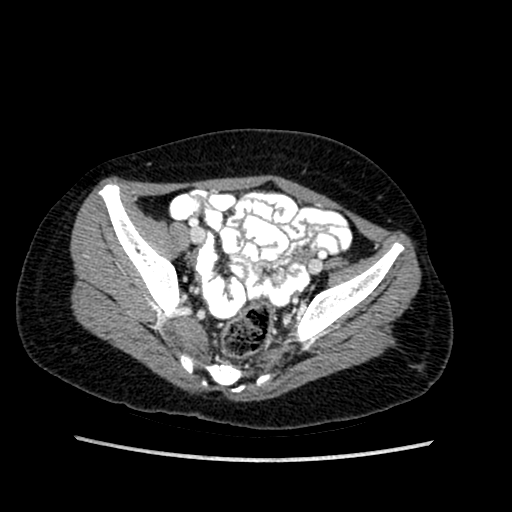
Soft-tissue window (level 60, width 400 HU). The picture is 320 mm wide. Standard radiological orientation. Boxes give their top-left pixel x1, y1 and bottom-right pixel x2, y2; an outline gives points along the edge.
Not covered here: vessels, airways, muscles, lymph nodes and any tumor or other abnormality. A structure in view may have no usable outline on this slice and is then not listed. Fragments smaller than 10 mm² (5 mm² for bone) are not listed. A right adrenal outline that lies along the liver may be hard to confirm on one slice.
Axial CT, female, 10 years old, with intravenous and oral contrast.
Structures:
Small bowel: outline [195, 189, 232, 193, 237, 200, 247, 192, 273, 192, 289, 197, 299, 207, 308, 205, 335, 210, 346, 219, 351, 242, 346, 250, 336, 255, 326, 249, 315, 252, 306, 262, 310, 276, 308, 284, 295, 293, 286, 306, 277, 307, 267, 298, 256, 298, 247, 301, 232, 316, 217, 318, 206, 307, 195, 271, 198, 249, 211, 228, 200, 213, 179, 221, 174, 220, 169, 212, 173, 198]
Rectum: x1=220 y1=302 x2=273 y2=359
Bone: outline [108, 184, 116, 185, 119, 188, 120, 201, 124, 210, 141, 237, 174, 267, 180, 300, 172, 310, 171, 316, 163, 309, 159, 310, 158, 304, 137, 268, 117, 238, 108, 209, 99, 193]; x1=181 y1=356 x2=192 y2=372; x1=206 y1=365 x2=240 y2=384; x1=232 y1=387 x2=241 y2=391; x1=257 y1=375 x2=269 y2=384; outline [396, 242, 402, 245, 403, 249, 372, 291, 319, 333, 301, 341, 297, 334, 297, 327, 313, 299, 319, 293, 364, 272]
Body surface (skin): outline [238, 128, 295, 130, 337, 140, 379, 166, 410, 201, 425, 229, 431, 261, 447, 292, 453, 314, 453, 343, 449, 359, 439, 378, 424, 394, 352, 421, 292, 431, 254, 431, 190, 417, 143, 413, 98, 399, 50, 375, 27, 354, 16, 326, 18, 279, 30, 242, 56, 202, 88, 171, 112, 158, 198, 134]